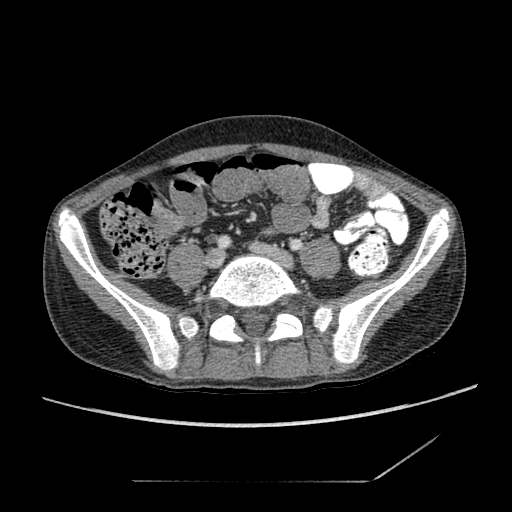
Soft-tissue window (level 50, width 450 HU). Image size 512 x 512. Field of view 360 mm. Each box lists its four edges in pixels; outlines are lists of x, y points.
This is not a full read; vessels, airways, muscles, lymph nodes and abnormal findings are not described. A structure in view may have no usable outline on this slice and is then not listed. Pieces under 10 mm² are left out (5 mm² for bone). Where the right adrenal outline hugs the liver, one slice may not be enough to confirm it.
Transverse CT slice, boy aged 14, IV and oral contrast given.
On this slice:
Small intestine: outline (249, 152) (276, 154) (307, 163) (342, 164) (377, 180) (396, 194) (406, 210) (409, 229) (404, 240) (394, 248) (389, 231) (378, 224) (346, 245) (333, 237) (331, 230) (335, 225) (361, 214) (368, 207) (367, 198) (355, 189) (344, 189) (334, 194) (326, 228) (311, 225) (296, 233) (273, 235) (269, 235) (267, 230) (272, 225) (272, 206) (280, 199) (276, 195) (262, 192) (235, 201) (220, 201) (207, 193) (204, 197) (205, 220) (168, 237) (153, 217) (159, 208) (171, 203) (168, 190) (170, 170) (183, 163) (222, 160)
Large intestine: outline (143, 179) (152, 180) (159, 189) (161, 202) (151, 219) (168, 243) (161, 272) (150, 279) (135, 279) (118, 268) (100, 230) (98, 214) (100, 206) (107, 198); left=348, top=227, right=391, bottom=277
Skeleton: outline (65, 209) (79, 222) (92, 259) (100, 273) (113, 286) (138, 303) (166, 315) (178, 346) (176, 363) (173, 367) (164, 369) (154, 363) (148, 341) (137, 322) (125, 307) (78, 262) (61, 240) (61, 227) (58, 221) (60, 214); left=180, top=318, right=198, bottom=339; outline (248, 256) (263, 257) (276, 263) (285, 272) (297, 291) (282, 294) (273, 301) (262, 305) (237, 305) (223, 297) (212, 297) (210, 291) (223, 270) (234, 260); left=210, top=315, right=241, bottom=341; left=256, top=348, right=259, bottom=363; left=269, top=313, right=302, bottom=340; left=314, top=308, right=331, bottom=331; outline (443, 208) (447, 211) (449, 218) (446, 222) (448, 236) (427, 263) (380, 306) (363, 333) (357, 357) (348, 363) (339, 361) (334, 354) (333, 342) (339, 326) (338, 318) (341, 309) (398, 279) (413, 261) (432, 217)
Outer skin contour: outline (252, 114) (290, 116) (326, 126) (431, 186) (453, 204) (463, 230) (465, 284) (461, 304) (449, 328) (433, 345) (384, 373) (357, 381) (283, 391) (178, 391) (115, 375) (79, 359) (57, 334) (44, 297) (44, 242) (56, 206) (78, 188) (175, 132) (207, 120)